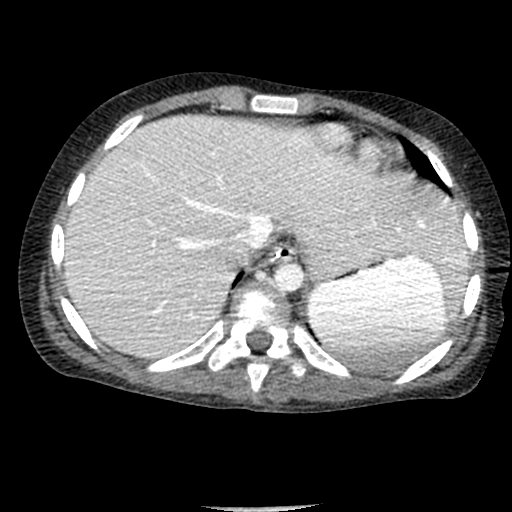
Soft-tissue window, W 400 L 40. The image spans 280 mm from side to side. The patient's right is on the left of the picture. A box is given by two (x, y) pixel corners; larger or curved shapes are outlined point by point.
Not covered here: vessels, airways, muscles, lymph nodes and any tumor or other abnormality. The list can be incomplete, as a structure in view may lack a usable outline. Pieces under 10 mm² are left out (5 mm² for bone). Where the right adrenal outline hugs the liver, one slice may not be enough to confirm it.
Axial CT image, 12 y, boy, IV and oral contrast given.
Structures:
Vertebral canal: (247, 331)-(270, 350). The left lung is at outline (404, 140) (412, 144) (427, 158) (441, 181) (440, 184) (421, 175) (412, 165) (402, 142). Heart at (318, 122)-(384, 164). Esophagus at (271, 247)-(288, 261). The liver is at outline (175, 115) (206, 115) (286, 124) (306, 134) (329, 154) (363, 168) (401, 170) (432, 184) (455, 207) (466, 242) (468, 270) (460, 310) (450, 317) (444, 276) (437, 263) (426, 255) (393, 254) (314, 283) (302, 248) (285, 232) (270, 238) (245, 261) (210, 327) (188, 345) (157, 358) (141, 358) (103, 342) (85, 323) (68, 291) (64, 269) (68, 221) (87, 181) (117, 144) (135, 131). Stomach: outline (397, 257) (421, 258) (436, 268) (445, 310) (441, 337) (422, 354) (396, 369) (377, 371) (348, 363) (328, 349) (312, 330) (308, 317) (310, 295) (321, 284). The bone is at (52, 226)-(64, 263); outline (63, 300) (69, 302) (86, 326) (89, 335) (94, 343) (93, 346) (89, 345) (80, 336) (68, 320) (62, 307); (68, 175)-(83, 203); outline (137, 116) (140, 119) (134, 128) (119, 142) (108, 147) (106, 143) (112, 134) (125, 122); outline (251, 293) (261, 296) (267, 302) (261, 307) (263, 318) (258, 319) (245, 335) (245, 343) (249, 349) (247, 355) (232, 357) (219, 369) (215, 370) (209, 364) (210, 357) (215, 350) (214, 347) (195, 363) (165, 371) (156, 371) (152, 368) (159, 360) (194, 343) (218, 322) (222, 323) (223, 335) (215, 346) (222, 345) (230, 338) (234, 324) (244, 318) (239, 314) (240, 308); (248, 364)-(267, 390); (252, 96)-(297, 113); (268, 327)-(288, 357); outline (296, 327) (301, 328) (321, 349) (342, 365) (345, 369) (345, 374) (339, 375) (313, 365) (294, 340) (294, 329); (294, 366)-(303, 375); outline (445, 342) (449, 342) (449, 347) (443, 356) (436, 363) (423, 373) (408, 381) (399, 381) (400, 378) (414, 363); (428, 153)-(451, 184); (463, 215)-(477, 249); (464, 276)-(479, 313). Body surface (skin) at outline (188, 72) (224, 72) (308, 88) (390, 94) (437, 112) (465, 135) (493, 181) (510, 222) (511, 241) (510, 281) (503, 296) (499, 332) (483, 372) (469, 391) (447, 399) (414, 399) (339, 411) (270, 413) (202, 407) (141, 395) (70, 377) (44, 361) (26, 331) (18, 293) (22, 237) (44, 177) (71, 133) (99, 105) (139, 84).